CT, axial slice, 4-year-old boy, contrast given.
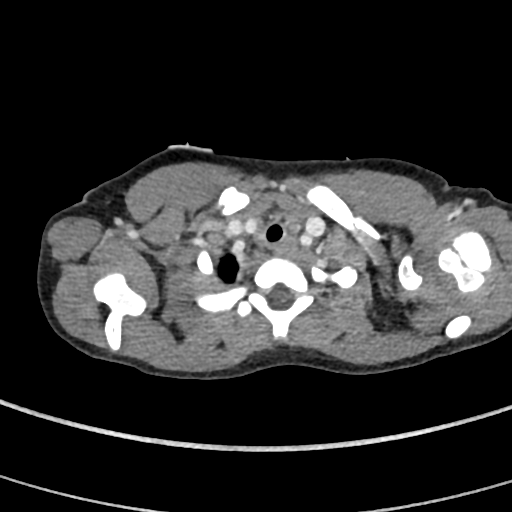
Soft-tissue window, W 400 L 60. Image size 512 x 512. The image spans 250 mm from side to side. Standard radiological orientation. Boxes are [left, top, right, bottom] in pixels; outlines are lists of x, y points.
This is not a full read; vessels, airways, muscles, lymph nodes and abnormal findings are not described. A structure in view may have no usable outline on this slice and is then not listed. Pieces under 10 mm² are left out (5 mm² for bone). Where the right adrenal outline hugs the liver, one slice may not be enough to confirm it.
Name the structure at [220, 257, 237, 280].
Right lung.
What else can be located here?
- Spinal canal: [266, 283, 294, 310]
- Esophagus: [276, 238, 295, 253]
- Bones: outline 114,273 121,274 124,277 127,286 145,302 145,307 140,314 125,314 122,316 120,325 120,345 117,349 113,349 110,346 105,334 105,323 112,309 105,302 98,300 94,294 94,286 101,279; [197, 251, 212, 274]; [198, 288, 245, 312]; [219, 187, 249, 215]; outline 252,293 257,293 261,295 266,301 267,306 271,310 275,311 284,311 289,309 302,295 311,296 313,299 305,309 297,314 290,321 285,336 276,337 273,334 273,327 271,322 253,304 251,303 249,305 251,308 250,311 244,316 238,313 237,310 239,304 244,301 246,302 250,294; [254, 258, 307, 292]; outline 316,186 324,186 331,190 347,206 354,218 358,217 371,226 377,232 379,237 377,239 373,238 360,229 357,229 355,231 348,229 311,202 308,199 307,194 312,188; outline 346,266 355,270 357,276 353,284 346,288 343,288 337,282 333,281 329,277 327,277 323,281 316,281 312,276 311,270 313,267 320,269 328,275 331,275; [398, 256, 421, 290]; [438, 232, 491, 292]; [446, 316, 470, 337]
- Skin surface: outline 175,145 195,145 227,154 271,159 392,158 426,168 456,184 480,188 510,200 510,333 421,365 374,375 346,375 309,367 281,366 219,380 172,379 149,375 79,351 52,328 40,302 37,269 44,230 53,216 96,186